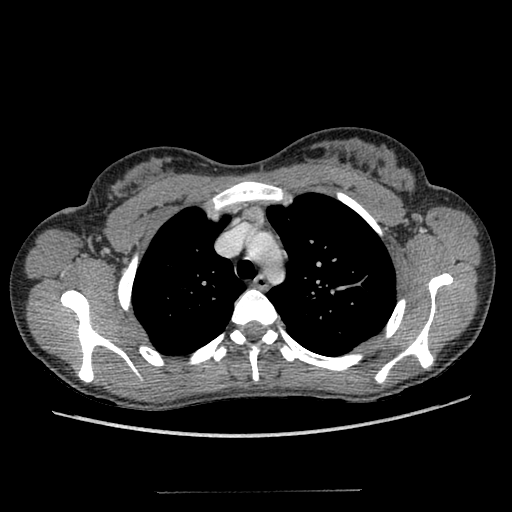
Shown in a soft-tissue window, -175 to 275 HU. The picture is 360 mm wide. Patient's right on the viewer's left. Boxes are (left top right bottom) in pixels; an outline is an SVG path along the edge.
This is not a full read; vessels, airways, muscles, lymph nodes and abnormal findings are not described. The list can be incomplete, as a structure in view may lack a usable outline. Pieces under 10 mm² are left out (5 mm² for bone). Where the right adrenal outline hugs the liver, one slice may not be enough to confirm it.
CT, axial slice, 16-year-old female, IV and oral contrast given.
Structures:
| Organ or tissue | Where |
|---|---|
| Right breast | outline M155 147L178 148L197 154L215 164L222 174L221 176L169 175L141 189L109 211L101 215L94 214L88 207L87 199L96 177L125 156Z |
| Right lung | outline M189 208L199 210L214 230L213 250L231 264L233 274L243 288L233 299L229 318L220 332L189 351L166 353L159 350L138 318L133 289L140 266L156 235L167 222Z |
| Spinal canal | (243 321 264 338) |
| Esophagus | (255 274 266 287) |
| Left lung | outline M305 194L326 196L358 215L382 243L393 269L394 304L384 324L348 350L333 355L313 351L297 341L268 296L272 289L284 283L289 265L288 252L268 218V211L274 207L286 209Z with a hole M358 281L361 282L358 286L333 295L329 292L336 285Z |
| Left breast | outline M340 127L378 132L399 142L415 156L424 172L427 186L422 213L410 212L391 189L347 167L326 162L271 158L304 136Z |
| Bones | outline M69 290L80 293L87 300L89 305V321L91 328L98 335L120 349L133 364L137 373L118 353L104 345L97 344L93 347L91 352L93 378L90 381H85L80 378L78 373L82 364L83 352L77 336L79 320L77 319L75 312L62 305L60 300L62 295Z; outline M135 258L137 264L133 281L131 284L129 302L127 308L124 309L118 297V287L125 271Z; outline M142 346H146L155 351L161 358L162 364L160 366L151 364L140 353V348Z; outline M222 334L223 337L215 348L217 350L223 347L225 349V353L223 356L218 360H216L213 356H210L206 360L199 363H194L192 361L193 355L196 351Z; outline M245 181L257 182L279 188L282 192V198L277 200H243L224 205L218 209L214 207L213 199L217 195Z; (230 330 245 344); (232 289 277 325); (249 346 258 380); (262 330 277 344); outline M281 330L303 348L315 354L331 358H337L346 355H358L360 357L357 362L343 370H331L328 368L316 366L305 362L297 357L290 361L283 356L281 351V349L288 344L284 339Z; outline M339 193L346 195L359 204L374 219L381 232L380 233L375 230L358 212L340 200L338 198Z; outline M443 273H448L451 276L452 281L450 284H444L440 286L437 289L434 297L435 311L428 330L427 344L428 350L433 358L432 362L427 367H423L416 354L411 353L404 355L392 365L388 370L384 380L382 382H378L375 378L378 372L386 364L404 352L413 343L427 323L431 310V296L428 289V284L432 278Z; outline M401 300L404 301L405 305L400 324L397 329L388 337L387 324L396 305Z |
| Skin surface | outline M336 127L375 130L403 144L418 159L428 178L461 197L487 231L495 259V279L487 314L471 346L444 372L395 395L362 403L309 397H256L148 411L121 407L78 393L61 382L30 352L16 325L10 301V275L16 256L41 222L82 202L96 178L112 163L138 150L169 146L191 150L227 164H246L266 158L308 134Z |